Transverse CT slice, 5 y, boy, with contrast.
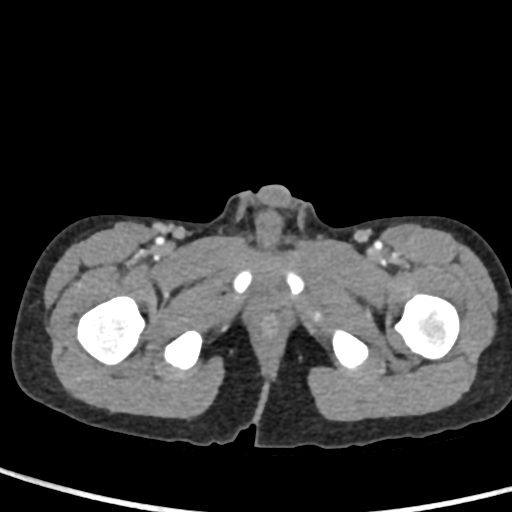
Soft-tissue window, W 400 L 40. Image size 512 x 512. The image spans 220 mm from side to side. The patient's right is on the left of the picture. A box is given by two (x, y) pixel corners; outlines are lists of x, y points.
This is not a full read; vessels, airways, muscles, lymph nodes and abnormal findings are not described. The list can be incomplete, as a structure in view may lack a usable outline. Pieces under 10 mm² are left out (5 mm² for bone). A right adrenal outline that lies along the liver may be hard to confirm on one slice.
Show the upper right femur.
Outline (117, 297) (126, 297) (134, 302) (144, 325) (133, 349) (120, 361) (107, 364) (96, 359) (81, 344) (77, 329) (84, 314); area 6.0 cm².
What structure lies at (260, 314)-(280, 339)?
Rectum.
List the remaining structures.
Upper left femur: outline (416, 295) (439, 298) (449, 303) (457, 313) (457, 335) (448, 351) (440, 357) (431, 358) (416, 353) (395, 329) (396, 324) (404, 314) (405, 305); area 5.5 cm²
Remaining bones: (164, 331)-(201, 369); (234, 271)-(251, 292); (287, 273)-(303, 294); (333, 330)-(367, 368)
Body surface (skin): outline (266, 186) (291, 192) (334, 224) (428, 215) (455, 220) (476, 232) (510, 271) (510, 407) (474, 425) (428, 437) (337, 449) (272, 449) (246, 438) (219, 445) (192, 445) (115, 433) (53, 411) (22, 389) (11, 359) (14, 325) (29, 276) (42, 252) (61, 231) (79, 220) (108, 214) (203, 220) (218, 212) (236, 195)